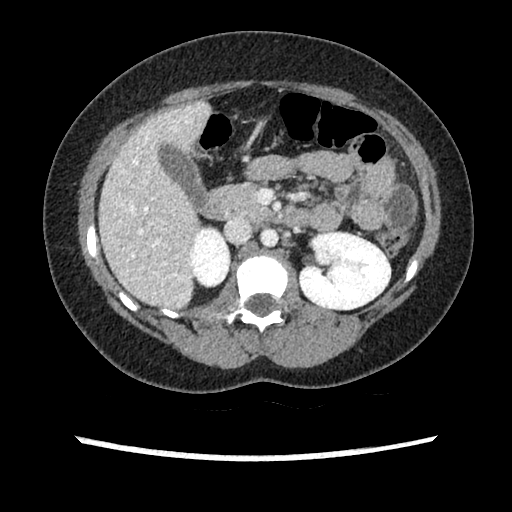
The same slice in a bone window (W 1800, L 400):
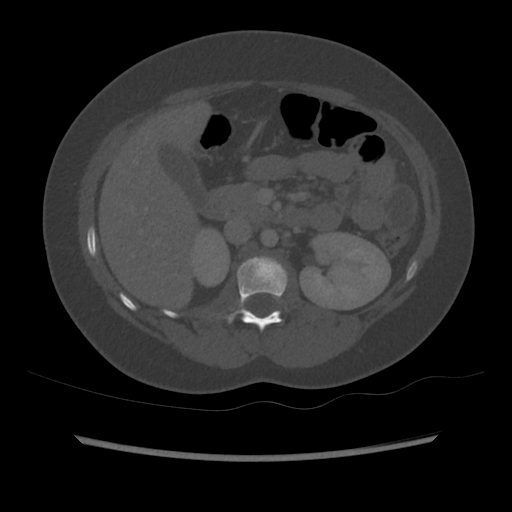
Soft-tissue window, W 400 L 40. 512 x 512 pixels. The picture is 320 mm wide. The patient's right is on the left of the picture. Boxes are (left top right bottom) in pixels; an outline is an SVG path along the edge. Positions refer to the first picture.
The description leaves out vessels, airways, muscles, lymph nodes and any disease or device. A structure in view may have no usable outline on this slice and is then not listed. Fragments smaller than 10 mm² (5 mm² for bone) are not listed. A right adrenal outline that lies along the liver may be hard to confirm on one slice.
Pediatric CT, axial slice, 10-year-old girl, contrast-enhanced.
On this slice:
Liver: outline M196 101L206 102L210 111L191 150L163 139L155 147L159 167L184 195L197 222V230L186 250L192 279L191 298L180 309H167L134 297L114 275L100 239L99 200L115 156L134 132L156 114Z
Gallbladder: outline M163 141L171 142L181 147L193 160L199 179L206 192L203 210H195L182 190L160 166L156 156V150L158 145Z
Right kidney: (188 225 230 287)
Large intestine: outline M213 111L226 113L231 118L235 130L232 138L225 146L213 149L205 158L201 159L195 157L192 152L194 149V144L198 140L210 114Z; outline M288 90L305 92L368 112L378 120L380 128L376 132L354 137L342 149H326L315 143L294 141L287 137L277 111L279 97Z; outline M412 226L413 231L407 243L398 251L394 258H391L388 255L384 248L377 242L374 237V234L379 231L402 232Z
Duodenum: outline M224 184L225 185L220 194V204L224 214L229 219L215 220L203 217L200 214L206 208L208 192L211 189Z
Pancreas: (221 183 267 221)
Small intestine: outline M367 134H379L385 138L395 163L397 181L409 186L415 195V219L403 230L385 227L365 230L348 217L343 218L333 230L289 226L285 217L294 208L310 209L318 203L332 200L334 182L323 175L300 171H292L286 177L274 180H252L245 174L248 163L260 156L289 155L303 150L345 152L356 138Z
Spinal canal: (247 294 276 316)
Left kidney: outline M333 231H344L371 242L383 252L390 265L391 274L385 288L370 301L353 309L338 310L318 305L309 300L300 287V271L314 262V252L308 241L317 234Z
Skeleton: (87 227 96 256); (119 292 136 310); (162 309 177 317); outline M242 308L250 311L258 317L267 316L273 311L278 310L280 312L279 316L282 320L277 323H270L265 326L262 330H260L258 326L254 323L244 322L241 318L243 315L239 312L236 313L232 320L229 322L227 317L235 311Z; (237 256 287 306); (406 261 416 279)
Outer skin contour: outline M241 30L313 36L343 44L376 60L409 86L436 115L455 143L465 167L473 209V245L465 277L455 298L434 328L407 354L348 383L302 388L258 382L212 393H186L150 385L120 370L91 343L70 316L52 279L44 241V195L54 156L77 117L112 81L142 60L189 40Z